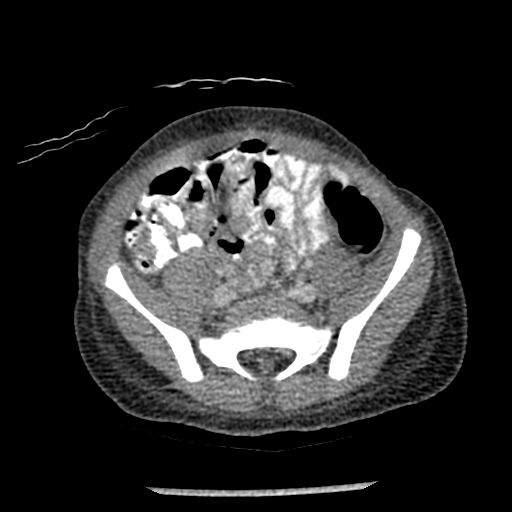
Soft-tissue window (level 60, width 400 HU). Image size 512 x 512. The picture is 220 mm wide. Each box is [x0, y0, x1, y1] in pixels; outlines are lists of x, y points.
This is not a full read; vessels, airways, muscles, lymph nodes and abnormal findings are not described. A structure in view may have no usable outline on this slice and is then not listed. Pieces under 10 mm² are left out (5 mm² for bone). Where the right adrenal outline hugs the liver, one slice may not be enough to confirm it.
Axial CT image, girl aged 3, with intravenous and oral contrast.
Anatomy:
Small intestine at outline 250,136 264,138 307,158 325,162 337,172 337,176 324,179 317,187 317,195 331,223 335,240 305,257 291,272 285,271 277,260 270,278 261,288 251,293 240,293 226,282 214,263 179,252 158,206 139,205 136,200 160,169. Large intestine: outline 134,206 145,209 156,208 177,249 177,253 171,262 161,272 150,277 140,273 124,245 123,225; outline 330,178 339,179 361,189 383,216 386,226 385,237 377,251 368,258 358,257 350,252 336,235 332,218 320,194 321,185. Skeleton at outline 114,264 119,268 127,286 135,298 150,313 186,335 195,361 202,374 201,379 189,381 183,377 172,348 162,333 126,299 105,284 108,269; outline 275,317 316,330 328,329 331,333 325,349 314,361 280,380 276,377 296,358 297,354 291,348 263,346 240,350 236,354 237,362 253,379 231,368 215,364 200,348 199,341 203,338 219,339 230,330 251,323 253,320; outline 408,228 415,231 420,237 413,259 403,275 377,305 360,330 350,356 347,374 341,379 335,379 329,375 329,369 340,330 348,320 363,311 384,286 398,256 403,233. Outer skin contour at outline 238,105 288,108 327,122 355,143 388,177 423,200 437,215 451,245 467,308 464,356 457,373 440,392 419,403 329,429 233,437 130,415 94,381 80,354 74,330 77,233 87,204 118,167 167,124 203,109.